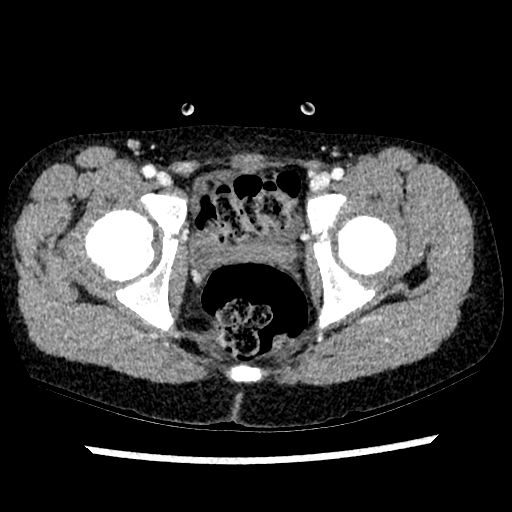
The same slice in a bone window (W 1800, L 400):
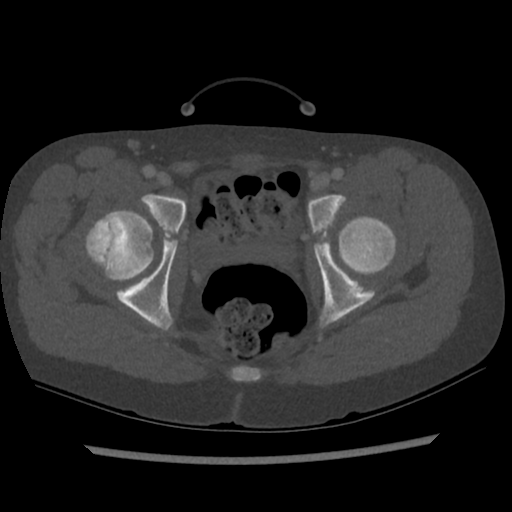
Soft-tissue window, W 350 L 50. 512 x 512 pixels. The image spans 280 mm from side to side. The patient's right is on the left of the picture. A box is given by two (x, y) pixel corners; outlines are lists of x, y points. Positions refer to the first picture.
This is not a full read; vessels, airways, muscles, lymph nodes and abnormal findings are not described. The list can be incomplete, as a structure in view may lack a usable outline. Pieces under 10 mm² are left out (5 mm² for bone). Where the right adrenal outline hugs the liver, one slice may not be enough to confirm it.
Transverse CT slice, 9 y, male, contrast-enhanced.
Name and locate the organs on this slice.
Right femoral head: outline (119, 210) (139, 214) (147, 221) (153, 232) (151, 262) (138, 274) (123, 280) (106, 276) (88, 254) (85, 246) (88, 232) (93, 224) (105, 214)
Urinary bladder: outline (193, 233) (199, 238) (211, 240) (219, 246) (238, 245) (250, 242) (294, 242) (296, 264) (289, 268) (274, 261) (258, 258) (240, 258) (221, 261) (200, 269) (195, 267) (189, 258) (189, 240); outline (218, 169) (231, 169) (232, 173) (230, 179) (216, 181) (211, 184) (202, 192) (192, 208) (192, 194) (196, 178) (205, 172)
Large intestine: outline (281, 167) (295, 167) (303, 175) (301, 229) (295, 237) (288, 241) (255, 239) (217, 243) (194, 230) (194, 208) (214, 184) (229, 183) (238, 172)
Rectum: outline (233, 261) (259, 261) (282, 267) (299, 282) (309, 301) (311, 317) (305, 336) (286, 351) (258, 363) (243, 364) (216, 350) (210, 340) (214, 324) (198, 303) (201, 285) (209, 271) (218, 264)
Left femoral head: outline (362, 216) (377, 218) (387, 224) (395, 241) (395, 250) (391, 260) (385, 267) (374, 273) (355, 271) (345, 264) (339, 253) (340, 230) (350, 220)
Other bones: outline (146, 194) (175, 196) (185, 200) (186, 203) (184, 220) (178, 232) (170, 237) (177, 240) (177, 248) (169, 275) (167, 294) (172, 323) (166, 330) (145, 320) (123, 304) (116, 295) (116, 291) (148, 276) (161, 260) (164, 231) (141, 200); (231, 366)-(260, 381); outline (326, 194) (341, 194) (345, 197) (335, 219) (327, 228) (327, 236) (324, 239) (329, 241) (332, 257) (352, 279) (357, 280) (366, 290) (372, 289) (374, 295) (343, 317) (321, 327) (320, 316) (324, 306) (324, 290) (313, 246) (320, 240) (322, 233) (312, 232) (307, 205) (309, 200)
Outer skin contour: outline (190, 124) (387, 136) (426, 144) (452, 158) (481, 194) (491, 221) (501, 268) (503, 314) (495, 341) (486, 355) (463, 373) (392, 405) (315, 425) (269, 429) (161, 421) (92, 401) (35, 378) (20, 354) (1, 298) (1, 213) (16, 174) (37, 152) (65, 138) (100, 132) (159, 130)